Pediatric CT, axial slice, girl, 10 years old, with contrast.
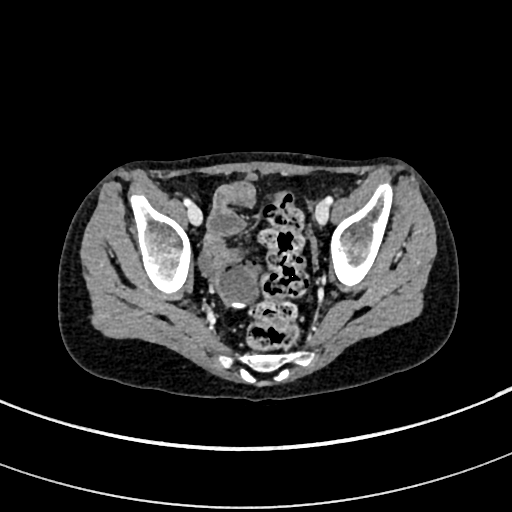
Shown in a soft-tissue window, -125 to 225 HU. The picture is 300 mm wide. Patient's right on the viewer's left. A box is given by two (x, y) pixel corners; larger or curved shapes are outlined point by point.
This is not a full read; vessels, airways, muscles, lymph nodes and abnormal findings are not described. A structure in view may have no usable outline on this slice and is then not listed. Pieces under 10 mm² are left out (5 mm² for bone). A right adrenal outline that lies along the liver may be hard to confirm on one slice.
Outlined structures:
[{"structure": "small intestine", "location": ["outline (242, 180) (256, 188) (256, 204) (252, 209) (232, 207) (247, 226) (225, 241) (229, 247) (248, 248) (248, 257) (262, 264) (265, 270) (258, 276) (257, 299) (246, 307) (231, 308) (221, 300) (208, 275) (200, 270) (198, 254) (202, 248) (214, 191) (221, 184)", "(311, 236)-(317, 262)"], "area": "18.7 cm²"},
{"structure": "large intestine", "location": ["outline (283, 190) (293, 194) (294, 206) (304, 215) (301, 235) (305, 243) (301, 254) (306, 259) (304, 269) (309, 274) (310, 284) (307, 291) (298, 298) (287, 296) (265, 298) (261, 292) (261, 278) (268, 269) (266, 264) (268, 250) (258, 241) (257, 236) (260, 230) (271, 228) (272, 225) (260, 213) (273, 195)"], "area": "14.5 cm²"},
{"structure": "rectum", "location": ["outline (263, 301) (288, 301) (297, 306) (298, 315) (295, 322) (298, 326) (298, 337) (286, 351) (282, 348) (260, 351) (249, 347) (246, 343) (247, 328) (253, 320) (248, 314) (249, 309) (254, 304)"], "area": "8.1 cm²"},
{"structure": "bones", "location": ["outline (133, 195) (142, 195) (157, 212) (178, 224) (187, 236) (190, 246) (188, 271) (185, 281) (175, 291) (169, 293) (162, 291) (147, 274) (131, 203)", "(220, 357)-(231, 366)", "(240, 370)-(254, 382)", "outline (295, 353) (302, 353) (290, 361) (287, 361) (270, 370) (255, 369) (241, 359) (244, 356) (283, 356)", "(275, 370)-(288, 380)", "(296, 358)-(311, 365)", "outline (383, 184) (391, 188) (392, 199) (376, 256) (365, 275) (357, 283) (347, 285) (339, 280) (333, 267) (331, 255) (333, 233) (341, 222) (359, 211)"]},
{"structure": "skin surface", "location": ["outline (251, 150) (302, 152) (349, 161) (385, 156) (408, 164) (421, 176) (443, 207) (459, 265) (457, 314) (441, 348) (420, 365) (372, 383) (276, 401) (200, 399) (138, 389) (102, 379) (81, 367) (68, 352) (60, 334) (58, 266) (68, 228) (82, 201) (107, 174) (129, 162) (176, 161) (205, 154)"]}]